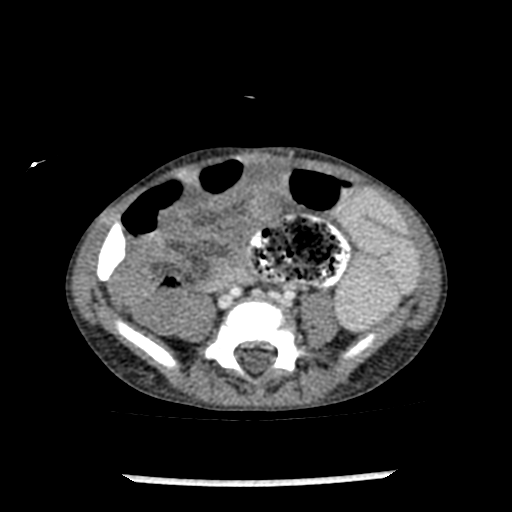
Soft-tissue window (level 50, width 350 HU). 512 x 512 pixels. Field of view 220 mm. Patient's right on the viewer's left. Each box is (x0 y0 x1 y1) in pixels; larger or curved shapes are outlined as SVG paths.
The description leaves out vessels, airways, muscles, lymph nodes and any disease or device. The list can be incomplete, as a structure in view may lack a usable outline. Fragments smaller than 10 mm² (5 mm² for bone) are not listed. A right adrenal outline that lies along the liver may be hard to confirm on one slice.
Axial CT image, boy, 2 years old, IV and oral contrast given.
On this slice:
| Structure | Location |
|---|---|
| Small intestine | outline M236 156L321 164L340 174L339 186L346 190L354 188L355 176L364 181L402 215L415 236L421 257L420 277L415 290L374 327L358 334L348 332L336 319L334 297L350 264L353 246L346 233L326 217L312 211L288 209L259 225L247 240L245 264L255 283L229 285L209 293H190L167 334L149 329L119 308L110 299L106 283L127 254L126 234L117 219L122 208L153 182L194 166Z; about 58.7 cm² on this slice |
| Large intestine | (97 223 125 280); outline M287 212L318 216L335 225L346 237L351 256L343 274L332 286L273 283L257 277L251 271L246 259L250 239L260 227Z; (340 179 353 188); about 13.7 cm² on this slice |
| Skeleton | outline M119 322L125 324L129 328L141 334L162 348L168 353L174 361V364L172 366H168L159 362L145 350L124 336L118 328Z; outline M245 302H264L280 311L281 320L277 329L286 330L292 334L293 344L299 353L291 370L274 366L278 349L266 340L242 341L233 349V356L240 371L224 367L215 358L206 356V350L216 341L230 312Z; outline M371 334L373 337L365 347L354 354L347 355L351 349L359 342Z |
| Outer skin contour | outline M254 146L303 148L336 158L370 174L398 192L417 210L433 231L441 249L447 274V293L439 320L429 338L392 377L348 401L279 413H224L163 401L117 377L90 348L70 312L66 299L70 259L84 231L103 210L181 156L200 150L223 151Z |